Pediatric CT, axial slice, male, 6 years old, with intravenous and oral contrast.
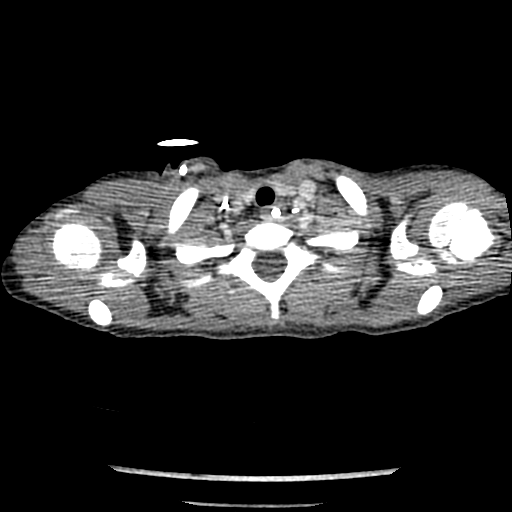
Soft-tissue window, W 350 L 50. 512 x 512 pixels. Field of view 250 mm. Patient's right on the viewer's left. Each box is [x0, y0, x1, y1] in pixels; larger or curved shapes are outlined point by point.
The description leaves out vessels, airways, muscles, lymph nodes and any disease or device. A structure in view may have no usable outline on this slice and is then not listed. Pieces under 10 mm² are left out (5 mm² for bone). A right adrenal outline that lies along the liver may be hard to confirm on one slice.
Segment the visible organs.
Spinal canal: [252, 250, 287, 281]
Esophagus: [269, 205, 283, 219]
Skeleton: [53, 224, 100, 268]; [89, 299, 111, 324]; [101, 273, 128, 286]; [118, 242, 145, 275]; outline 191,188 196,191 196,196 193,205 185,219 179,226 176,229 171,229 168,226 170,222 170,211 172,205 182,193; [176, 245, 233, 264]; outline 269,222 283,226 292,233 286,243 274,248 248,247 254,252 251,267 260,279 265,282 273,282 281,276 287,265 285,250 289,244 294,244 316,257 297,274 283,291 277,301 276,317 272,315 269,300 262,293 238,276 223,273 220,270 221,266 227,265 247,245 246,234 251,229 259,224; [308, 231, 357, 249]; outline 342,176 354,182 362,191 365,198 365,210 362,213 357,212 341,194 338,188 338,180; outline 403,222 405,224 404,231 406,239 410,243 417,246 417,252 414,255 408,256 404,259 396,259 393,257 390,250 392,234 394,230; [398, 260, 435, 275]; [418, 286, 441, 313]; outline 459,202 464,203 468,209 475,209 479,212 492,236 491,242 483,251 471,261 468,260 462,265 453,264 443,259 440,255 441,248 434,245 429,236 430,224 436,213 448,204
Outer skin contour: outline 190,158 207,158 238,170 262,169 301,158 321,158 371,171 412,164 445,164 471,172 488,182 510,208 510,291 424,327 397,333 339,333 313,339 284,336 208,339 112,335 29,305 1,287 1,258 22,229 43,210 107,174 123,170 158,170